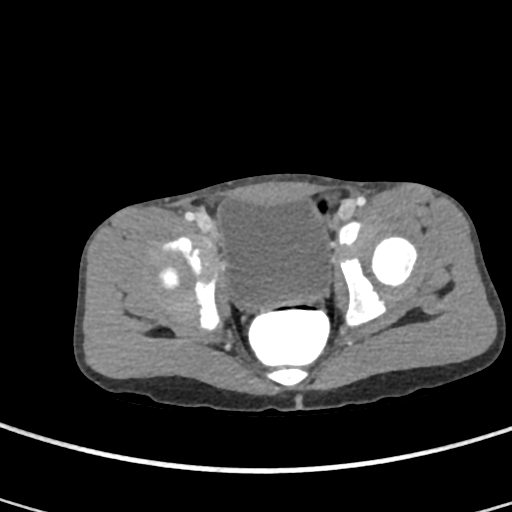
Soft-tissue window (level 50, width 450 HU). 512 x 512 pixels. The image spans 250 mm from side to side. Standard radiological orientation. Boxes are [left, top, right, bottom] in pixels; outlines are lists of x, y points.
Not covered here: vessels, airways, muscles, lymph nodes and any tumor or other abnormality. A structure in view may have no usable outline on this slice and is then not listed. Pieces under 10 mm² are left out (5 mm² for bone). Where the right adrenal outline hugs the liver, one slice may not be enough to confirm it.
Pediatric CT, axial slice, 5 y, male, contrast given.
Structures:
Right femoral head: [158, 266, 179, 290]; 1.0 cm². Urinary bladder at outline 228,198 258,203 306,198 311,202 325,225 331,252 330,282 323,296 257,309 243,308 231,298 217,221 218,206; 25.6 cm². Rectum: outline 302,301 317,302 327,312 330,329 321,354 308,367 272,368 263,365 254,355 247,338 253,317 265,308; 11.0 cm². Large intestine at [314, 196, 330, 219]. Left femoral head: [371, 236, 417, 285]; 4.2 cm². The other bones are at outline 180,238 188,239 191,243 191,246 198,251 197,255 201,266 198,273 184,259 182,256 182,252 179,249 165,247 167,244; [195, 281, 218, 329]; [269, 368, 306, 385]; [340, 222, 359, 244]; outline 355,258 359,263 363,276 371,284 378,299 383,303 385,310 376,317 367,321 351,325 348,323 346,318 350,301 350,293 340,264 346,260. Skin surface: outline 260,174 315,174 346,181 415,182 456,200 473,223 505,316 507,333 497,356 480,371 450,383 379,401 315,411 222,411 198,406 180,407 110,391 89,379 74,353 74,316 80,261 92,233 109,216 133,204.